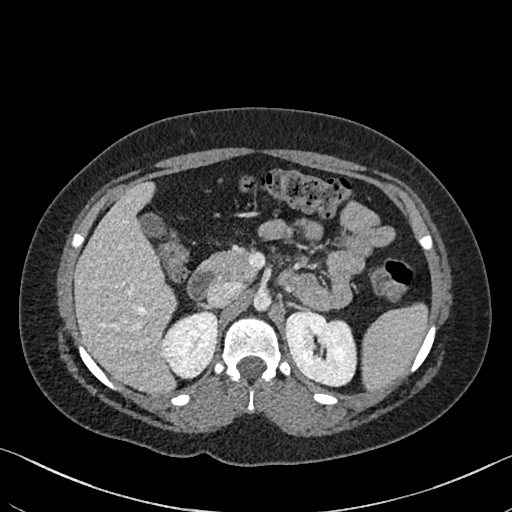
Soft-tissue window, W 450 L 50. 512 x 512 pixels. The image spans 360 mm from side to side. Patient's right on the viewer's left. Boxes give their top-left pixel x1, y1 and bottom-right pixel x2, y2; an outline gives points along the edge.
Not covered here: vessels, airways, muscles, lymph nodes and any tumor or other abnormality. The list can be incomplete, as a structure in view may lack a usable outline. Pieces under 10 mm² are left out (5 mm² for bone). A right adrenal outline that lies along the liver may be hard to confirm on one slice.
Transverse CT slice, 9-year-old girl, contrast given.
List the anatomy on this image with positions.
| Organ or tissue | Where |
|---|---|
| Vertebral canal | x1=237 y1=356 x2=263 y2=378 |
| Liver | outline [144, 182, 154, 185, 153, 194, 138, 211, 136, 221, 154, 249, 164, 278, 176, 298, 175, 309, 163, 328, 159, 345, 161, 357, 175, 382, 174, 387, 164, 393, 136, 389, 113, 377, 86, 347, 74, 303, 74, 273, 90, 237, 113, 205, 128, 190] |
| Gallbladder | x1=140 y1=213 x2=164 y2=237 |
| Spleen | outline [418, 302, 422, 302, 427, 308, 427, 325, 423, 341, 413, 361, 390, 384, 378, 389, 366, 388, 362, 382, 361, 371, 364, 334, 384, 313] |
| Pancreas | x1=199 y1=249 x2=257 y2=286 |
| Duodenum | x1=187 y1=269 x2=215 y2=300; x1=276 y1=268 x2=293 y2=285 |
| Small bowel | x1=258 y1=218 x2=324 y2=242; outline [352, 201, 357, 201, 374, 212, 382, 225, 393, 226, 395, 239, 389, 245, 375, 247, 365, 260, 364, 270, 350, 277, 349, 286, 353, 296, 347, 306, 327, 311, 314, 309, 294, 295, 290, 282, 300, 274, 309, 273, 322, 287, 332, 289, 327, 259, 331, 253, 345, 247, 340, 214] |
| Large bowel | x1=157 y1=226 x2=189 y2=283; x1=239 y1=174 x2=255 y2=193; outline [273, 167, 296, 170, 321, 180, 327, 177, 347, 178, 353, 185, 353, 194, 337, 207, 335, 217, 331, 220, 326, 220, 319, 214, 304, 214, 270, 195, 259, 184, 258, 179, 261, 174]; x1=370 y1=257 x2=415 y2=303 |
| Right adrenal | x1=197 y1=302 x2=207 y2=309 |
| Left adrenal | x1=286 y1=301 x2=309 y2=311 |
| Right kidney | outline [204, 311, 214, 314, 217, 320, 217, 336, 213, 356, 210, 362, 196, 376, 184, 378, 177, 375, 169, 366, 161, 353, 161, 344, 173, 324, 187, 316] |
| Left kidney | outline [298, 312, 318, 314, 327, 322, 342, 320, 349, 326, 356, 348, 356, 366, 352, 378, 347, 383, 338, 386, 326, 385, 310, 379, 297, 367, 288, 347, 286, 321, 292, 314] |
| Bone | x1=73 y1=234 x2=83 y2=246; outline [80, 347, 84, 349, 113, 387, 106, 385, 96, 377, 88, 368, 81, 357]; x1=171 y1=394 x2=189 y2=405; x1=215 y1=364 x2=223 y2=372; x1=222 y1=319 x2=280 y2=380; x1=248 y1=392 x2=253 y2=409; x1=280 y1=362 x2=289 y2=374; x1=314 y1=393 x2=336 y2=404; outline [432, 327, 434, 328, 434, 334, 433, 341, 429, 351, 422, 362, 414, 370, 412, 370, 412, 366, 416, 356, 425, 337]; x1=420 y1=236 x2=431 y2=248 |
| Body surface (skin) | outline [251, 107, 329, 114, 383, 134, 434, 174, 461, 210, 473, 233, 485, 267, 491, 302, 491, 326, 485, 355, 462, 395, 435, 420, 402, 439, 345, 457, 293, 465, 243, 466, 225, 463, 208, 455, 176, 457, 82, 427, 51, 403, 32, 376, 20, 339, 20, 284, 36, 228, 60, 191, 106, 148, 143, 126, 192, 112] |